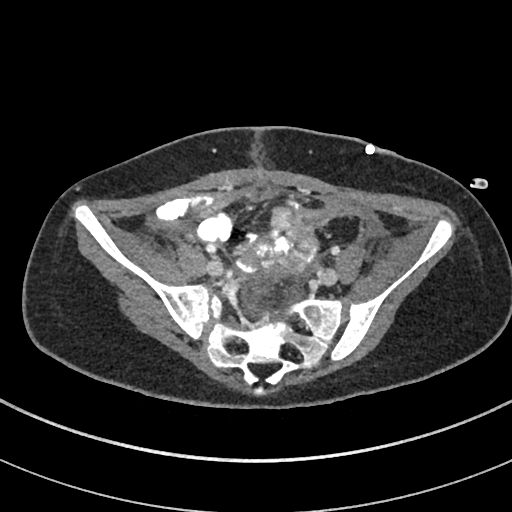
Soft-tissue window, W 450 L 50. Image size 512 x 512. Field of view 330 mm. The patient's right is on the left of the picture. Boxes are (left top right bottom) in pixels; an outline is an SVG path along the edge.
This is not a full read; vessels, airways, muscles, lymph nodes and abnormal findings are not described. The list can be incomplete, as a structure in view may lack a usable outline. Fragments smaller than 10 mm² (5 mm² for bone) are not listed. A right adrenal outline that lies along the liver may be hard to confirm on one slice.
Axial CT image, 13-year-old male, with contrast.
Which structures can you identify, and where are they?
[{"structure": "small bowel", "location": ["(156 195 214 220)", "(197 214 231 242)", "outline M286 200L296 202L301 209V232L307 238L317 240V248L313 257L301 270L277 263L251 272L241 270L234 260L233 250L246 239L249 232H268L272 210Z"]},
{"structure": "bone", "location": ["outline M79 206H86L120 252L156 281L167 286H202L206 289L208 319L201 323V332L198 337H192L177 323L158 293L143 278L120 263L101 246L76 217V209Z", "outline M310 298L338 301L341 304L339 324L332 336L322 341L327 346L316 362L309 366L304 365V356L300 351L284 341L279 345L278 358L298 367L286 371L275 383H270L266 380L280 370L283 364L276 363L273 359L249 361L246 367L257 378L250 384L244 378L245 373L241 367L217 366L212 361L207 351L210 344L208 339L216 324L231 330L249 332L279 322L298 334L313 336L306 321L297 311L292 310L294 305Z with a hole M232 334L248 342L250 351L247 354H228L225 351L221 341Z", "outline M441 220L447 222L451 227V233L445 243L388 293L379 305L367 331L359 343L344 357L333 359L332 352L350 321V308L352 304L364 303L377 297L404 275L421 257L436 226Z"]},
{"structure": "body surface (skin)", "location": ["outline M234 126H291L350 136L366 145L385 148L433 167L456 180L481 203L510 251V323L480 353L423 381L326 405L279 410L198 407L149 397L84 375L37 347L24 324L22 288L34 242L55 202L80 180L143 152L190 134Z"]}]